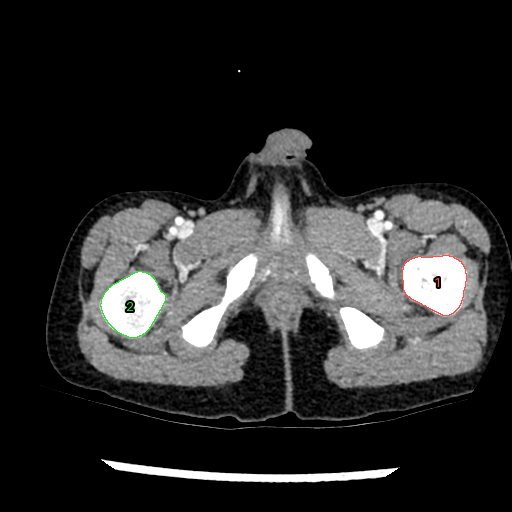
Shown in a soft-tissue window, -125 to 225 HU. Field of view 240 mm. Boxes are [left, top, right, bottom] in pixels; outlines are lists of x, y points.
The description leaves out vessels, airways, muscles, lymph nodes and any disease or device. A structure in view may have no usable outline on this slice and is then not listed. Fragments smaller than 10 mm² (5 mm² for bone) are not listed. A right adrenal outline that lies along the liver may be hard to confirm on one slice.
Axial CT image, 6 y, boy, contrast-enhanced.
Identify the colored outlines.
1: left proximal femur
2: right proximal femur
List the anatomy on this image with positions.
Right proximal femur: outline 137,271 150,274 166,296 149,329 137,337 128,337 117,332 107,322 100,303 108,287
Left proximal femur: outline 442,255 453,256 461,261 466,273 461,303 449,315 442,315 422,305 407,296 403,290 402,269 406,261 417,256
Other bones: outline 249,255 253,255 256,262 254,273 247,287 226,306 211,341 204,346 195,346 191,344 183,337 182,327 201,312 218,305 222,301 226,292 227,278 230,271 236,264; outline 310,254 315,256 328,269 328,274 332,280 333,295 331,297 323,295 316,288 316,285 311,280 306,261 307,256; [340, 307, 383, 348]
Skin surface: outline 284,129 304,135 316,167 341,192 357,193 407,183 445,183 470,192 492,213 510,239 510,301 491,353 474,385 465,393 438,403 350,421 284,417 241,422 161,413 82,389 64,379 48,354 46,318 62,257 84,216 106,198 124,192 161,190 198,197 213,196 228,184 242,162 269,136